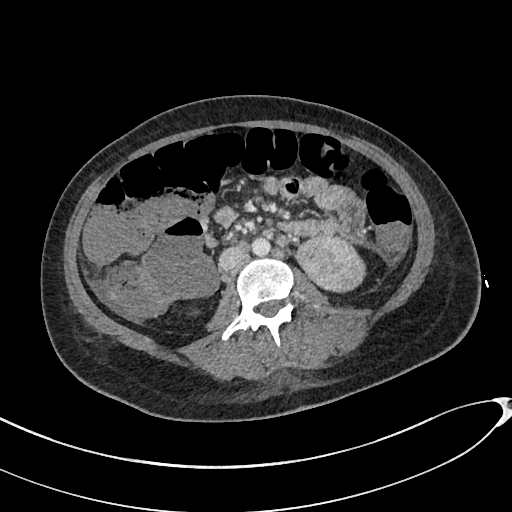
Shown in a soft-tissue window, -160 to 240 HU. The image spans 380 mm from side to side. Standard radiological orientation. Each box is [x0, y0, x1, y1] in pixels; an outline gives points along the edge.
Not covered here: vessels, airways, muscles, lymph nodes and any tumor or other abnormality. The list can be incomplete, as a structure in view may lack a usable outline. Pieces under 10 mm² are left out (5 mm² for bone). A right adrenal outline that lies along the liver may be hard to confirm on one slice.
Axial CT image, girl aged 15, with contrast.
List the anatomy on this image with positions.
- Large intestine: outline 255,125 328,134 344,143 351,160 346,169 332,180 325,180 298,163 285,171 268,171 258,177 246,175 239,167 229,169 223,177 201,245 201,252 215,263 219,272 218,290 208,297 174,301 155,318 139,318 124,312 107,291 98,267 86,258 82,249 84,221 104,183 128,160 164,144 213,131 245,133; outline 370,167 380,168 411,203 414,223 405,255 390,257 380,249 374,240 373,227 367,216 358,183 360,174
- Small intestine: [205, 232, 217, 249]; outline 223,206 226,206 239,212 239,215 226,227 222,227 213,219 214,212; outline 309,175 328,184 347,186 361,198 366,230 363,245 356,245 336,233 308,235 286,248 281,248 275,243 273,230 278,222 304,218 328,219 335,212 316,206 311,196 284,199 266,193 259,187 260,180 265,176 305,178
- Left kidney: outline 326,235 337,236 346,241 364,261 363,280 349,291 336,292 324,289 305,273 295,259 295,250 304,240
- Bones: outline 264,259 277,260 285,264 293,277 289,293 285,297 260,301 252,308 254,313 270,318 288,304 292,306 290,320 283,321 278,326 279,345 265,324 259,325 255,330 250,325 245,329 237,329 227,339 222,339 228,326 242,311 242,301 237,287 241,272 250,263
- Skin surface: outline 244,94 295,98 343,110 379,126 418,154 448,189 467,224 481,272 479,305 469,329 449,350 392,379 341,399 294,413 248,421 179,421 157,417 87,386 59,358 46,328 40,292 46,233 67,185 107,145 172,108 208,98